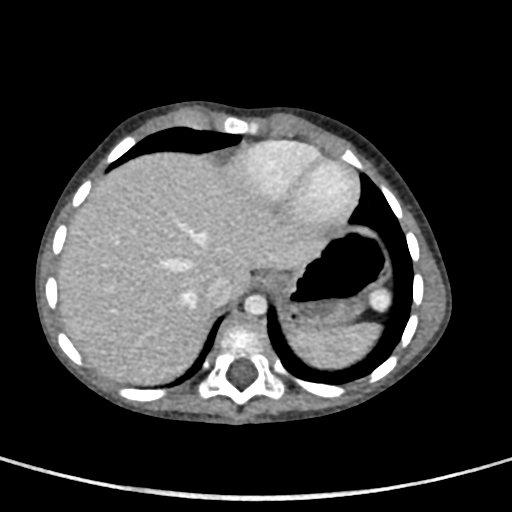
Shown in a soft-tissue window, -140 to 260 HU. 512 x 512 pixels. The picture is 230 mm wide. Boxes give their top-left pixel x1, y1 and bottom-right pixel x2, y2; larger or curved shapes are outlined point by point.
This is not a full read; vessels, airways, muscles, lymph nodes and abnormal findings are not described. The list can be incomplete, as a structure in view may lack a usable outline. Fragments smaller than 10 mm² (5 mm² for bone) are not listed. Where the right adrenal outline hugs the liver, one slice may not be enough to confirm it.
CT, axial slice, male, 2 years old, with contrast.
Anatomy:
- Liver: outline [157, 153, 206, 156, 227, 163, 263, 203, 301, 222, 326, 227, 332, 232, 292, 270, 251, 267, 248, 270, 248, 288, 235, 297, 232, 297, 234, 287, 227, 277, 212, 277, 207, 286, 212, 313, 192, 362, 167, 381, 123, 384, 92, 366, 68, 338, 59, 311, 59, 260, 70, 225, 101, 179, 132, 160]
- Right lung: outline [171, 128, 190, 128, 192, 130, 232, 134, 236, 136, 238, 140, 232, 145, 202, 152, 179, 150, 152, 151, 142, 153, 116, 164, 119, 158, 143, 139, 162, 130]; outline [214, 327, 215, 329, 210, 345, 204, 353, 199, 366, 191, 372, 190, 369, 204, 351, 208, 338]
- Spinal canal: x1=226 y1=359 x2=257 y2=390
- Heart: outline [269, 140, 290, 140, 315, 146, 331, 159, 354, 169, 358, 179, 358, 198, 342, 223, 328, 226, 298, 219, 259, 198, 249, 188, 235, 169, 232, 157, 250, 144]
- Esophagus: x1=258 y1=270 x2=288 y2=292
- Left lung: outline [362, 175, 382, 194, 405, 238, 412, 274, 407, 320, 389, 354, 367, 373, 338, 382, 320, 378, 316, 381, 304, 379, 287, 369, 276, 351, 268, 331, 270, 313, 274, 314, 281, 337, 297, 360, 314, 372, 334, 374, 349, 370, 370, 357, 379, 345, 396, 306, 394, 263, 385, 240, 372, 226, 352, 220, 362, 195]
- Stomach: outline [346, 226, 367, 228, 378, 236, 389, 262, 387, 279, 369, 292, 364, 311, 351, 320, 325, 325, 282, 320, 277, 295, 287, 286, 292, 273]
- Spleen: outline [282, 322, 308, 326, 374, 322, 381, 324, 383, 330, 374, 346, 360, 360, 340, 369, 325, 370, 309, 365, 293, 350, 285, 337]
- Large intestine: x1=368 y1=286 x2=392 y2=313
- Bones: x1=46 y1=279 x2=57 y2=305; x1=54 y1=227 x2=65 y2=252; x1=58 y1=335 x2=79 y2=362; x1=74 y1=183 x2=89 y2=204; x1=109 y1=138 x2=133 y2=160; x1=122 y1=389 x2=162 y2=401; outline [235, 331, 247, 332, 255, 338, 255, 348, 267, 361, 270, 373, 283, 387, 283, 391, 278, 397, 256, 394, 238, 403, 224, 394, 208, 397, 204, 397, 201, 394, 200, 387, 215, 368, 218, 357, 231, 350, 226, 341] with a hole [244, 350, 251, 355, 258, 370, 258, 377, 245, 390, 238, 391, 226, 379, 225, 372, 234, 354, 237, 351]; x1=224 y1=118 x2=247 y2=132; x1=301 y1=382 x2=341 y2=397; x1=344 y1=152 x2=359 y2=166; x1=372 y1=358 x2=395 y2=380; x1=384 y1=189 x2=401 y2=215; x1=402 y1=317 x2=417 y2=344; x1=407 y1=234 x2=419 y2=258; x1=414 y1=276 x2=423 y2=302
- Skin surface: outline [189, 101, 246, 108, 310, 110, 335, 119, 362, 135, 396, 170, 431, 228, 451, 294, 450, 314, 443, 333, 426, 356, 405, 375, 365, 401, 334, 413, 276, 423, 224, 425, 164, 419, 126, 409, 94, 392, 61, 363, 45, 337, 36, 305, 36, 261, 50, 215, 72, 176, 115, 128, 146, 110]